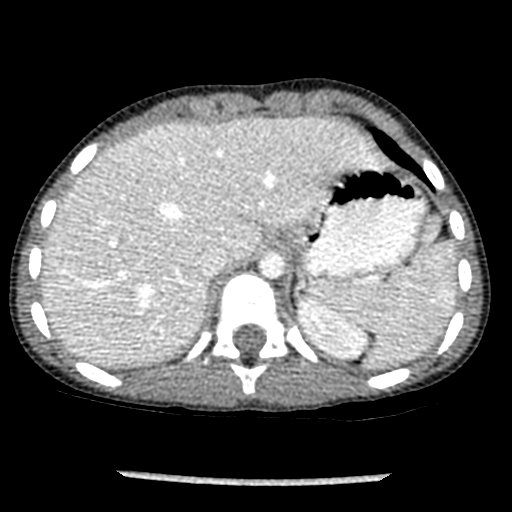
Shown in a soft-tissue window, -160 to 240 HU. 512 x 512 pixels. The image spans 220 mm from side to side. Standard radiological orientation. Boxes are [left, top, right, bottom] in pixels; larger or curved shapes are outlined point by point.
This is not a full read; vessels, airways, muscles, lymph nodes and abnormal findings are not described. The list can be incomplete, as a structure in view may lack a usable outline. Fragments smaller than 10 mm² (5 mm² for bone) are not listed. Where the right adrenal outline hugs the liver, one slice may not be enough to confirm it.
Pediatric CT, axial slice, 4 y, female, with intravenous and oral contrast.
On this slice:
The liver is at outline 254,115 305,116 346,122 365,135 375,155 374,161 349,165 340,170 320,188 310,208 296,224 270,228 247,259 232,260 222,266 207,289 203,315 195,335 170,357 152,365 120,368 98,365 70,353 50,323 42,302 40,280 50,228 81,172 109,146 152,126 164,123 209,124. Spinal canal: outline 246,328 254,328 258,330 263,336 261,346 255,353 252,354 244,353 236,344 236,338 238,334. Esophagus at [276, 229, 299, 249]. Stomach at outline 358,166 382,166 410,177 427,199 423,225 409,254 390,269 311,277 299,250 302,231 333,179. The left kidney is at outline 308,299 329,307 343,319 360,328 366,337 367,344 365,349 356,357 344,359 330,355 318,347 304,332 298,319 298,310 301,302. Spleen at outline 434,213 438,213 440,219 432,242 449,240 455,254 456,297 452,315 438,339 419,357 388,369 367,369 363,361 375,336 326,302 307,294 302,286 318,281 382,276 401,269 413,256 422,230. Left lung: outline 376,130 382,132 391,139 420,168 424,176 419,176 412,170 404,167 390,157 382,149 376,140 374,136 374,131. The bones are at [29, 247, 41, 277]; [31, 302, 49, 337]; [41, 200, 56, 226]; [71, 144, 96, 173]; [76, 363, 120, 386]; [188, 332, 211, 358]; outline 242,274 260,278 273,292 274,313 284,328 283,343 286,352 280,356 267,358 260,356 259,353 267,340 266,330 251,322 240,324 232,331 232,343 239,352 237,357 216,355 213,352 218,341 216,332 221,320 224,288 232,278; [232, 364, 265, 393]; [286, 326, 316, 361]; [369, 368, 408, 388]; [424, 160, 443, 188]; [438, 312, 463, 353]; [449, 211, 464, 239]; [458, 260, 471, 290]. Skin surface at outline 295,78 334,79 381,96 418,129 460,187 479,229 490,282 487,321 468,359 444,379 417,391 374,401 289,412 205,412 131,405 73,389 41,369 23,348 12,323 10,268 26,213 59,162 107,117 153,94 191,85 257,84.